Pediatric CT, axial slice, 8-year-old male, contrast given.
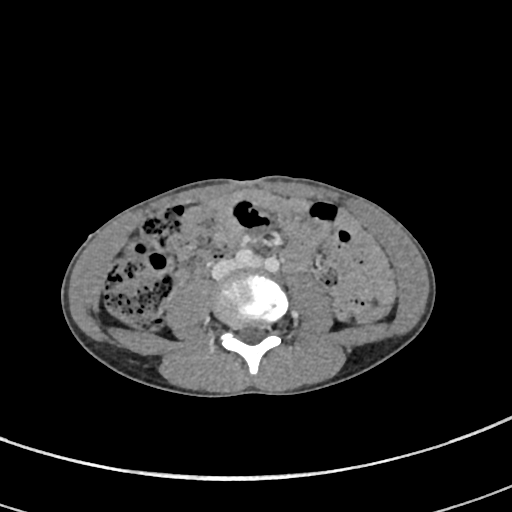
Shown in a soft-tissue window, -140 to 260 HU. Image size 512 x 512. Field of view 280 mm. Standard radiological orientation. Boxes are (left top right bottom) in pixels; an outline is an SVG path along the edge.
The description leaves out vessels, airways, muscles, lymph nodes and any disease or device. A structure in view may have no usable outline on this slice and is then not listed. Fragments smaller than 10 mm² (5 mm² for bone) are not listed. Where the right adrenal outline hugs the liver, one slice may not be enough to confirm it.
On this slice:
Small intestine: outline M246 188L334 202L347 209L372 235L389 261L396 283L393 303L368 305L350 320L339 321L328 291L315 275L308 272L285 273L282 270L279 252L287 237L280 228L259 239L245 234L241 244L229 256L216 261L207 275L180 283L181 258L169 249L168 242L183 229L186 209L197 202Z; about 46.0 cm² on this slice
Large intestine: outline M180 202L185 205L183 225L165 245L179 259L175 292L165 308V325L156 332L134 329L106 311L102 299L106 275L148 215Z; outline M373 305H392L393 307L388 315L380 321L367 325L358 323L354 318L355 316L360 311Z; about 22.1 cm² on this slice
Skeleton: outline M225 334H229L237 340L251 346L258 344L269 336H276L279 339V342L275 346L264 352L259 360L257 370L253 373L250 371L246 360L240 354L235 351L227 349L223 345L222 337Z; outline M252 276H261L274 282L284 294L287 301V308L284 313L276 319L267 320L260 317H250L241 312L240 308L251 299L250 289L246 282Z
Outer skin contour: outline M265 176L315 180L370 200L396 218L419 243L431 265L435 296L425 324L402 349L363 373L313 391L290 395L252 392L227 397H198L158 389L125 377L101 363L78 342L62 309V282L76 251L95 230L127 208L191 182L210 178L243 181Z